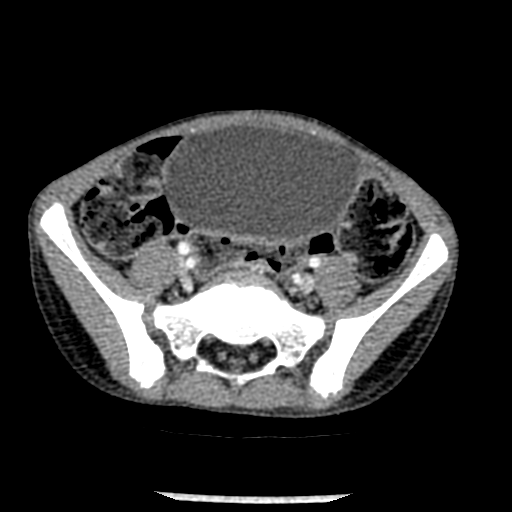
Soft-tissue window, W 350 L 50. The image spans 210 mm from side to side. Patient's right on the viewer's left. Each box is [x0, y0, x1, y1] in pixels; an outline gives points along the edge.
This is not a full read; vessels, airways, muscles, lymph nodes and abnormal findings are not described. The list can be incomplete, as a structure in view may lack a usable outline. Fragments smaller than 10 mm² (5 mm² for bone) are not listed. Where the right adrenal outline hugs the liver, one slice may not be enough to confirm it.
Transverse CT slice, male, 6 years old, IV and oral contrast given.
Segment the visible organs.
| Structure | Location |
|---|---|
| Large intestine | outline 178,132 182,136 163,165 162,187 172,213 190,230 213,238 252,243 288,244 315,238 335,226 346,214 360,186 363,165 369,163 391,182 411,216 415,237 407,261 389,277 367,283 357,278 340,255 333,253 310,256 302,269 284,279 274,277 262,265 201,278 196,273 198,258 195,252 181,239 161,241 125,260 103,255 87,241 80,226 79,210 84,194 137,143 153,136 |
| Urinary bladder | outline 225,123 259,123 288,128 322,138 349,151 360,164 360,179 345,213 319,234 285,242 229,237 186,224 172,209 164,189 166,163 189,136 |
| Bones | outline 55,203 62,206 75,244 96,277 114,294 131,304 141,306 141,320 147,335 161,351 164,366 161,376 149,387 141,386 141,383 130,375 127,344 109,306 41,226 42,216; outline 224,283 234,283 238,287 259,286 272,291 293,309 320,318 324,325 322,335 292,365 279,364 272,373 245,379 242,383 238,376 259,372 277,357 278,348 269,337 262,336 249,343 232,343 206,333 197,342 194,355 179,357 174,353 167,334 155,325 155,309 158,306 182,306 196,295; [197, 360, 226, 375]; outline 432,234 437,234 443,241 447,249 446,260 399,297 375,320 353,351 343,373 341,388 335,393 329,392 324,397 310,384 311,375 316,362 330,346 336,322 339,319 368,314 387,301 410,275 |
| Skin surface | outline 235,109 296,112 338,128 409,175 441,205 453,223 459,243 459,260 443,320 427,350 408,375 367,409 330,421 293,422 129,403 102,393 80,378 61,356 46,329 32,289 28,263 27,221 38,194 55,179 115,146 150,136 187,116 |